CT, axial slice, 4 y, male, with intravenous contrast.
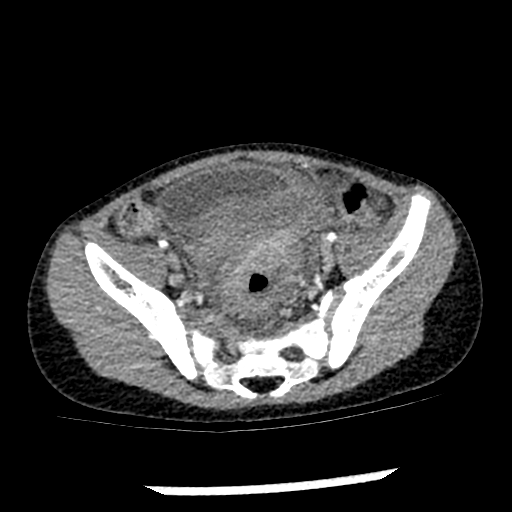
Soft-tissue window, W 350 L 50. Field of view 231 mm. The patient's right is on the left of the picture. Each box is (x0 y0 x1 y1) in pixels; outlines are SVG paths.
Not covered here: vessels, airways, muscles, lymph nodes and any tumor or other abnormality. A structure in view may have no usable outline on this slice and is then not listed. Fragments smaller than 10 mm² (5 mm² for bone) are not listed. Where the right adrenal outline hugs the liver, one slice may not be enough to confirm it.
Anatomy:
The small bowel is at outline M242 201L250 202L265 209L259 226L231 243L223 251L214 267H202L194 263L181 244L180 232L224 208Z. The large bowel is at outline M133 198L149 202L154 206L159 217L161 228L153 237L130 242L121 238L117 233L113 216L121 204Z; outline M289 169L361 182L379 202L381 219L372 225H335L322 230L309 246L301 284L294 298L257 321H235L225 316L217 304L216 276L220 261L231 246L257 232L270 213L294 193L295 182Z. Bladder at outline M238 165L272 168L289 178L293 189L286 197L270 202L244 199L232 201L177 230L166 225L160 216L158 203L169 188L198 172Z. Bone at outline M88 243L99 246L123 268L161 292L173 304L186 332V343L197 373L193 378L186 377L161 344L150 337L149 330L100 287L85 254Z; outline M328 292H331L332 300L322 318L328 343L324 355L315 360L316 373L313 376L294 384L278 396L271 393L285 381L283 375L255 374L241 377L238 382L256 395L252 398L208 382L204 374L205 367L194 354V331L213 341L211 359L230 367L236 365L246 354L240 347L241 344L253 340L264 342L280 339L317 320L320 311L313 306L319 308Z with a hole M292 344L304 351L306 357L303 361L287 362L278 355L282 348Z; outline M416 195L429 201L419 245L407 265L381 291L368 310L345 360L337 367H332L328 363L333 336L331 323L346 294L343 286L368 270L390 247L401 231L412 197Z. The body surface (skin) is at outline M266 141L316 146L405 174L433 188L450 204L472 242L482 286V311L477 334L459 364L425 387L370 405L251 423H182L124 416L90 409L57 391L46 380L34 359L27 327L32 277L40 255L57 227L94 200L167 161L209 148Z.